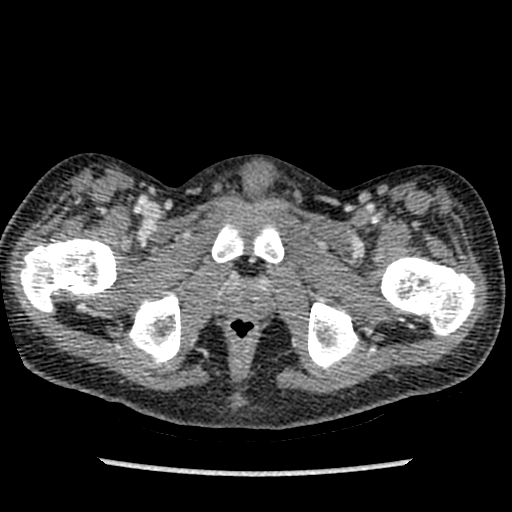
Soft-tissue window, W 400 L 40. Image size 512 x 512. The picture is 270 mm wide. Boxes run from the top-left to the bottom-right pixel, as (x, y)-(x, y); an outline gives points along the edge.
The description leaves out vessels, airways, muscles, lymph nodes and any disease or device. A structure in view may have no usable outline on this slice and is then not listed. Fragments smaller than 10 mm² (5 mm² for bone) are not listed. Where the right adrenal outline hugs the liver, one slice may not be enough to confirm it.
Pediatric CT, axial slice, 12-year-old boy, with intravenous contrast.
Outlined structures:
- Urinary bladder: outline (244, 277) (251, 277) (258, 281) (261, 288) (261, 300) (256, 308) (247, 312) (240, 312) (231, 306) (228, 300) (228, 288) (233, 281)
- Rectum: outline (234, 316) (250, 317) (256, 321) (258, 326) (254, 337) (247, 345) (243, 347) (238, 347) (232, 341) (227, 331) (228, 321)
- Right proximal femur: outline (78, 240) (97, 241) (111, 251) (117, 273) (115, 281) (105, 289) (89, 293) (58, 288) (51, 295) (51, 312) (37, 308) (22, 286) (21, 270) (24, 257) (40, 245)
- Left proximal femur: outline (402, 258) (447, 266) (472, 282) (473, 303) (466, 317) (454, 330) (439, 335) (426, 315) (398, 307) (385, 297) (381, 289) (384, 272)
- Other bones: outline (171, 294) (178, 300) (180, 344) (172, 357) (165, 361) (157, 362) (150, 353) (136, 345) (130, 336) (130, 332) (134, 325) (135, 316) (144, 302) (154, 302); outline (226, 226) (236, 231) (237, 236) (242, 242) (242, 252) (231, 259) (223, 262) (218, 262) (212, 256) (211, 251) (219, 233); outline (267, 228) (272, 228) (277, 232) (284, 252) (283, 257) (278, 262) (275, 263) (268, 261) (254, 252) (254, 242) (258, 236) (262, 234) (263, 230); outline (316, 302) (346, 314) (350, 318) (352, 330) (357, 338) (354, 346) (347, 354) (326, 367) (318, 365) (308, 351) (309, 318) (311, 308)
- Skin surface: outline (84, 153) (117, 158) (168, 184) (180, 183) (221, 160) (251, 154) (278, 158) (337, 187) (353, 186) (415, 165) (436, 165) (452, 170) (477, 192) (497, 237) (506, 299) (495, 342) (479, 368) (453, 387) (343, 419) (287, 430) (177, 425) (50, 383) (24, 362) (1, 300) (1, 228) (47, 171) (71, 156)